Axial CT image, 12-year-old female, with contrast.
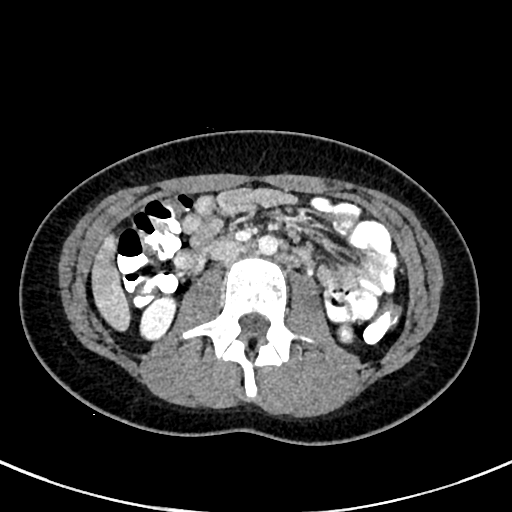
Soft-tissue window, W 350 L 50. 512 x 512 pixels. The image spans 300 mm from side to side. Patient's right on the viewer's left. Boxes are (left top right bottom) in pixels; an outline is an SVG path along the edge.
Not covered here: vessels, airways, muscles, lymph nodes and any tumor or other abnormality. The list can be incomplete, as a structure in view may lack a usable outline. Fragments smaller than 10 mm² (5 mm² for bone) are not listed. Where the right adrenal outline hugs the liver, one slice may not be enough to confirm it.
Anatomy:
| Structure | Location |
|---|---|
| Liver | outline M110 232H113L115 235L111 260L125 296L130 318L129 325L123 331L116 330L100 314L96 307L92 290L91 276L94 258L104 237Z |
| Duodenum | outline M225 234L227 235L226 239L213 246L209 251L205 265L200 274H194L192 270L193 267L204 248L212 241Z |
| Small intestine | outline M248 186L284 190L295 195L298 202L233 215L225 222L220 233L201 249L190 269L184 272L177 269L173 262L174 255L181 249L190 247V236L183 231L181 223L197 198L202 194H217L222 190Z; outline M314 195L326 196L335 204L352 202L362 208L363 220H377L390 233L391 251L397 255L399 263L394 291L384 292L373 314L364 321H330L326 316L322 284L291 248L303 242L312 243L315 245L313 258L326 265H347L358 260L329 220L310 204L309 200Z |
| Large intestine | outline M178 193L189 194L194 199L181 218L182 244L171 259L182 284L173 293L155 297L139 315H135L116 267V240L127 220L144 204Z; outline M385 294H390L402 306L403 309L401 317L396 327L386 337L374 344H368L362 338V332L365 326L374 316L380 304V301Z |
| Right kidney | outline M164 296L171 297L174 300L175 309L172 319L165 332L158 339L148 340L144 338L140 333V322L142 315L144 311L156 299Z |
| Left kidney | (338 325 352 343) |
| Skeleton | outline M245 259L265 260L279 268L286 294L283 324L290 332L309 338L308 341L291 339L288 358L279 365H256L260 347L269 342L266 335L271 322L254 309L238 318L240 332L235 339L243 344V354L252 365L256 386L254 396L246 394L242 365L218 357L209 335L183 336L185 332L214 320L223 311L227 275L233 264Z |
| Outer skin contour | outline M226 130L302 132L361 148L407 174L452 219L471 254L477 276V332L459 374L419 412L374 435L331 445L293 444L242 432L194 437L167 435L133 427L96 411L63 388L40 363L22 326L19 284L26 252L46 215L73 188L118 160L171 140Z |